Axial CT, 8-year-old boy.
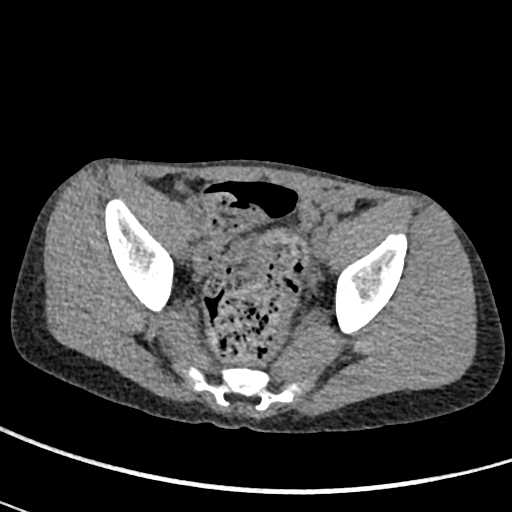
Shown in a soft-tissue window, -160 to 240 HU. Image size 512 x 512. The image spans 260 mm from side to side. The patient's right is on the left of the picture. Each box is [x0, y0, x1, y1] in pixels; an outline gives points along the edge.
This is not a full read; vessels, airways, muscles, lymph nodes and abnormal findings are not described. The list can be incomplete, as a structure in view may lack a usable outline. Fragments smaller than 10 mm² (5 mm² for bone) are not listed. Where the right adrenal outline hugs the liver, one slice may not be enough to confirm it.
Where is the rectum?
Outline 273,228 298,232 309,249 309,268 293,325 281,350 265,366 224,365 213,354 205,336 202,285 208,276 225,266 244,265 252,244.
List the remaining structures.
- Large intestine: outline 225,179 343,190 353,194 357,202 352,210 345,213 324,212 313,228 304,233 291,227 270,227 248,246 240,264 226,264 207,275 199,275 191,265 194,249 198,242 211,237 200,192 208,182
- Skeleton: outline 115,199 125,205 140,225 167,252 173,264 170,293 159,310 149,308 132,291 113,256 106,231 105,212 107,205; outline 192,368 201,375 203,381 207,385 214,388 221,386 225,382 223,373 225,370 245,368 262,372 267,376 268,379 263,389 270,394 278,395 292,385 295,385 297,389 291,390 293,396 290,401 272,401 262,410 256,408 256,406 262,401 262,397 259,394 252,393 247,395 239,391 224,391 222,397 227,402 227,405 222,405 217,401 215,395 211,391 207,389 198,390 194,387 192,377 189,373; outline 391,234 402,234 406,239 399,280 389,299 377,313 364,325 347,333 341,329 336,314 338,279 348,266 369,254
- Outer skin contour: outline 105,158 161,162 278,162 371,184 408,189 431,198 466,233 487,274 505,341 503,367 495,385 473,405 432,419 360,431 287,434 227,429 155,417 97,397 37,369 21,356 11,333 11,305 24,252 40,210 57,187 83,166